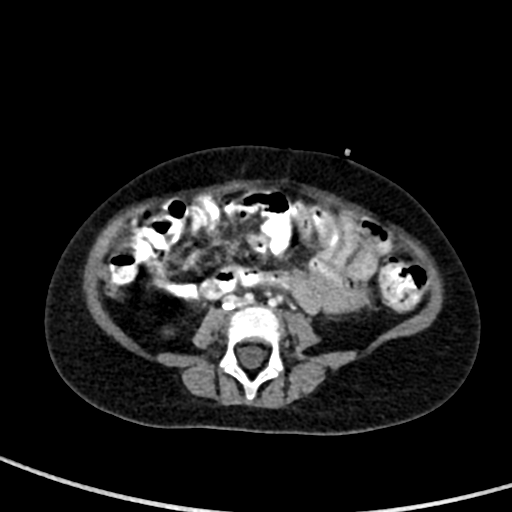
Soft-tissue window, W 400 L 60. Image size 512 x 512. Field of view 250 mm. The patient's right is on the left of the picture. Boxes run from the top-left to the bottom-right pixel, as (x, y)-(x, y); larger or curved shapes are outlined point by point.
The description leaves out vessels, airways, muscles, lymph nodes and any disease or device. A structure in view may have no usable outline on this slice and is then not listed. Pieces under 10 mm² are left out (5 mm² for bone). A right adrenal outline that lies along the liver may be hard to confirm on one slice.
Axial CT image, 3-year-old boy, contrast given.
On this slice:
Small intestine: outline (256, 188) (272, 188) (293, 199) (317, 202) (370, 218) (396, 235) (395, 249) (383, 253) (379, 259) (370, 282) (371, 297) (366, 308) (346, 314) (313, 316) (305, 313) (284, 291) (269, 287) (235, 289) (212, 303) (169, 296) (150, 284) (145, 264) (180, 245) (192, 218) (190, 197) with a hole (293, 220) (299, 226) (299, 238) (316, 253) (309, 260) (306, 271) (261, 271) (255, 265) (236, 263) (239, 260) (263, 263) (273, 259) (287, 260) (292, 254) (288, 243) with a hole (208, 265) (218, 269) (204, 280) (175, 284) (170, 279) (173, 274) (186, 269) (203, 276). Large intestine: outline (172, 196) (183, 199) (190, 212) (189, 222) (180, 242) (140, 265) (137, 277) (127, 287) (130, 293) (127, 300) (118, 302) (111, 299) (100, 287) (98, 270) (115, 233) (131, 217); (379, 253)-(430, 314). Right kidney at (160, 324)-(177, 339). Skeleton: outline (255, 307) (269, 310) (277, 321) (277, 348) (282, 368) (275, 377) (262, 381) (255, 389) (253, 397) (249, 399) (244, 384) (225, 371) (220, 363) (228, 350) (229, 329) (232, 325) (232, 317) (237, 312) with a hole (249, 337) (262, 338) (272, 345) (272, 353) (268, 365) (253, 380) (250, 380) (237, 366) (233, 349) (236, 342). The outer skin contour is at outline (237, 144) (288, 146) (350, 156) (397, 183) (433, 217) (465, 267) (477, 299) (480, 319) (474, 362) (462, 384) (445, 402) (398, 425) (344, 435) (159, 428) (133, 423) (98, 409) (62, 379) (46, 344) (44, 309) (52, 274) (75, 231) (109, 195) (151, 166) (195, 150).